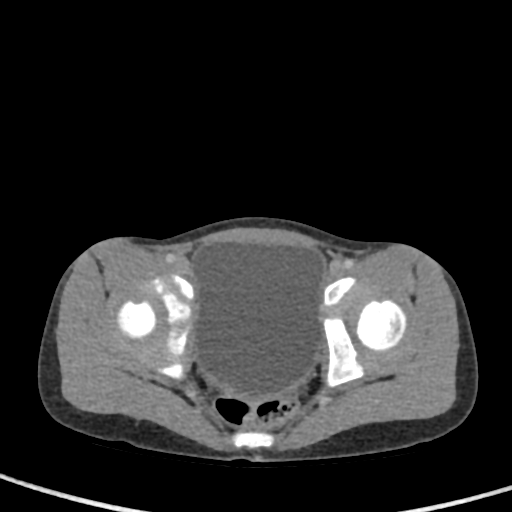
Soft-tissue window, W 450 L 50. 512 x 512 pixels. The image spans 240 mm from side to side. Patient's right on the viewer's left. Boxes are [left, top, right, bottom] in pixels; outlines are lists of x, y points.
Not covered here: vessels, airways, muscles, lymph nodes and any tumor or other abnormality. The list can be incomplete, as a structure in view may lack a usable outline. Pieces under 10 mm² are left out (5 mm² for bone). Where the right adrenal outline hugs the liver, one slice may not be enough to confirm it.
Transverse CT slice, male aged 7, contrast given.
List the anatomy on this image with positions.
- Right femoral head: outline 129,300 134,303 140,303 145,300 150,304 153,309 155,314 155,326 147,335 138,338 133,338 125,335 120,330 117,322 118,311 121,306
- Urinary bladder: outline 217,239 302,243 315,248 325,258 317,356 308,373 286,391 261,398 239,395 211,380 198,363 193,345 197,298 192,259 201,245
- Rectum: outline 220,394 228,394 249,400 289,397 296,402 297,406 289,417 273,427 237,426 226,423 216,414 213,405 214,400
- Left femoral head: outline 385,300 395,303 402,309 406,318 406,328 402,337 395,345 387,349 372,349 366,346 358,337 358,318 366,304 373,301 382,302
- Other bones: [162, 364, 181, 377]; outline 168,293 174,295 180,303 186,305 189,308 189,314 186,317 176,319 171,322 169,320 170,313 163,298 163,296; [169, 332, 185, 353]; [174, 276, 193, 298]; [235, 433, 271, 446]; outline 343,278 352,278 354,282 337,302 327,305 325,303 324,293 326,288 334,282; outline 334,318 341,320 356,353 355,360 361,367 363,373 359,377 332,386 328,382 330,353 324,322 326,319
- Skin surface: outline 243,217 280,218 346,238 400,243 425,253 442,266 461,294 475,345 477,390 466,417 446,434 402,449 276,463 223,461 151,451 91,437 56,420 40,396 38,357 54,292 72,262 94,244 110,238 161,238